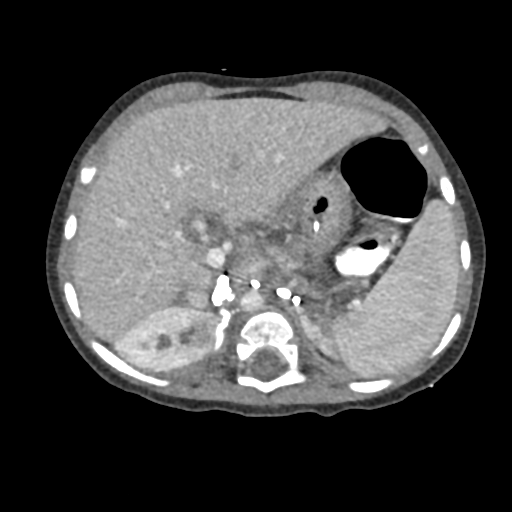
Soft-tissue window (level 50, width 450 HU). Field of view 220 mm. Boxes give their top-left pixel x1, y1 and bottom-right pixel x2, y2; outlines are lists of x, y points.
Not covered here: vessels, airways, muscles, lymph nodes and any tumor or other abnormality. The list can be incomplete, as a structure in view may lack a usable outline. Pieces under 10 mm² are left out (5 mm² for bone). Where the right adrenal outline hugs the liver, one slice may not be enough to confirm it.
Axial CT image, 3 y, male, with contrast.
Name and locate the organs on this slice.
Vertebral canal: x1=249 y1=349 x2=283 y2=382. Liver: outline [252, 98, 358, 106, 378, 113, 386, 125, 380, 130, 364, 133, 338, 149, 305, 174, 261, 216, 234, 222, 221, 210, 189, 207, 183, 214, 183, 229, 202, 246, 205, 260, 212, 267, 221, 269, 240, 255, 256, 251, 266, 257, 264, 275, 256, 278, 219, 272, 211, 284, 150, 311, 112, 342, 100, 339, 89, 327, 80, 306, 73, 274, 73, 255, 82, 208, 111, 148, 139, 116, 155, 108, 193, 100]; area 71.2 cm². The spleen is at outline [433, 198, 443, 200, 450, 207, 458, 240, 458, 281, 447, 325, 430, 351, 407, 369, 379, 377, 358, 375, 344, 363, 332, 339, 330, 322, 357, 307, 369, 294, 391, 266]; area 23.9 cm². Stomach at outline [313, 172, 327, 172, 337, 177, 347, 192, 350, 208, 347, 226, 339, 241, 324, 257, 318, 272, 305, 266, 280, 240, 275, 229, 262, 219, 298, 182]; area 10.0 cm². Pancreas at x1=266 y1=245 x2=300 y2=271. Large bowel: outline [375, 134, 404, 138, 426, 167, 430, 185, 419, 215, 400, 230, 399, 241, 390, 257, 367, 275, 355, 278, 342, 274, 335, 258, 348, 242, 362, 213, 339, 175, 336, 163, 349, 146]; area 16.6 cm². Left adrenal at x1=297 y1=306 x2=322 y2=344. Right kidney at outline [165, 308, 213, 312, 217, 320, 211, 349, 201, 358, 167, 371, 148, 370, 123, 360, 114, 351, 114, 343, 140, 320]; area 9.1 cm². The bone is at x1=64 y1=283 x2=80 y2=317; x1=65 y1=215 x2=76 y2=239; x1=81 y1=167 x2=95 y2=183; outline [92, 342, 95, 342, 103, 346, 136, 371, 146, 376, 166, 381, 167, 383, 165, 385, 157, 385, 120, 371, 108, 363, 98, 354, 93, 348]; outline [265, 312, 278, 313, 289, 324, 292, 336, 286, 342, 297, 347, 296, 370, 304, 378, 302, 381, 281, 385, 267, 392, 254, 386, 242, 385, 238, 382, 238, 378, 245, 376, 262, 382, 269, 382, 287, 372, 290, 369, 289, 362, 276, 347, 270, 345, 256, 348, 245, 359, 240, 359, 237, 352, 239, 343, 246, 344, 248, 342, 241, 335, 247, 322, 253, 316]; x1=350 y1=380 x2=390 y2=392; outline [456, 314, 459, 315, 460, 322, 455, 333, 444, 347, 433, 355, 433, 352, 439, 345, 445, 331]; x1=440 y1=177 x2=454 y2=204; x1=460 y1=240 x2=470 y2=268. Body surface (skin) at outline [328, 70, 374, 78, 408, 98, 433, 126, 467, 183, 483, 229, 485, 265, 475, 322, 458, 360, 433, 384, 395, 403, 333, 414, 258, 417, 184, 410, 156, 403, 108, 382, 85, 361, 64, 331, 54, 309, 46, 277, 46, 244, 53, 209, 70, 163, 87, 134, 125, 92, 163, 74, 199, 71, 259, 77].